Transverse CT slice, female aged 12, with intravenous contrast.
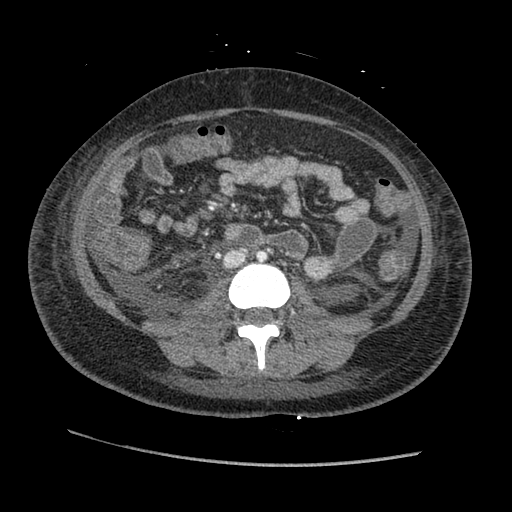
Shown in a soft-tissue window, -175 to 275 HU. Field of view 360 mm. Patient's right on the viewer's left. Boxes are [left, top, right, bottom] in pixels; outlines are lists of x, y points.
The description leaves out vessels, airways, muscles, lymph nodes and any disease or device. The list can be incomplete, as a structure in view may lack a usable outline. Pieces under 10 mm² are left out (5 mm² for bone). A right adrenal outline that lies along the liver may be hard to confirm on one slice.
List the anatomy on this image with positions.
| Label | Position |
|---|---|
| Small bowel | outline 144,208 151,209 157,214 165,213 176,222 182,222 189,215 195,214 199,222 197,224 194,234 191,236 181,235 171,227 169,229 169,232 167,234 164,234 155,225 145,225 142,223 138,217 138,213; outline 153,146 157,147 160,150 165,167 170,172 173,178 173,181 171,183 160,184 148,177 142,170 140,152 144,148; outline 283,155 338,167 342,180 357,196 368,201 368,214 377,229 373,243 361,257 319,279 312,278 298,259 284,255 269,244 235,248 224,236 225,228 238,222 248,223 265,235 293,229 305,237 308,254 326,256 333,252 342,227 332,216 342,204 330,199 325,185 295,177 300,199 300,215 296,218 282,213 286,198 280,184 266,188 237,183 234,186 236,193 232,195 220,190 219,179 223,172 216,165 220,158 228,156 235,161 251,161 |
| Large bowel | outline 109,225 116,225 141,232 150,237 149,258 144,267 137,271 126,271 103,259 94,257 91,254 89,247 90,241 102,229; outline 215,122 225,125 231,133 232,147 229,151 180,164 176,164 170,159 165,150 166,142 170,138 190,126; outline 381,177 391,179 397,186 404,188 408,191 414,202 413,207 407,211 394,215 382,214 376,206 374,196 374,185 376,181; outline 385,249 394,249 404,252 408,256 410,261 410,267 408,271 396,281 390,283 382,281 378,274 379,257 |
| Bone | outline 250,264 272,266 284,275 289,288 289,296 282,305 275,308 267,306 239,308 231,302 228,294 232,280 240,270; outline 271,323 277,327 279,334 276,336 270,336 267,339 264,350 264,367 260,369 258,366 258,360 254,344 250,339 240,336 238,334 238,330 243,325 251,324 257,327 263,327 266,324 |
| Body surface (skin) | outline 243,66 306,74 359,98 419,148 439,172 459,207 471,252 471,286 461,325 438,366 419,384 385,403 332,417 268,415 226,418 171,411 117,393 80,373 54,347 39,318 28,277 28,244 40,202 66,161 116,114 158,86 196,72 |